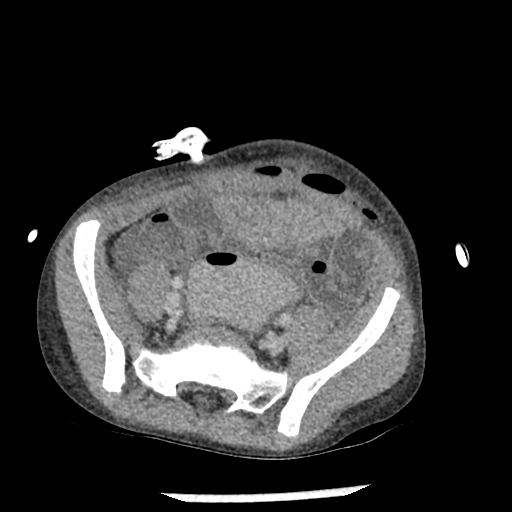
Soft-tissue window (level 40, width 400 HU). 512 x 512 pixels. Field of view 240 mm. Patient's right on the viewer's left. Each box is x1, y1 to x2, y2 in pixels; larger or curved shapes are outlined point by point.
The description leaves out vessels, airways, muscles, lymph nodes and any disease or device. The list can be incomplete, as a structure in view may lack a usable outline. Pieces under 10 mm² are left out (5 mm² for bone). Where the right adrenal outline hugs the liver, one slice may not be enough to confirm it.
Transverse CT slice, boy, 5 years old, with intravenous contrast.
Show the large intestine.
Outline [211, 249, 242, 252, 275, 267, 302, 286, 302, 296, 282, 308, 257, 333, 226, 323, 193, 325, 188, 319, 186, 281, 195, 258].
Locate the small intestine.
Outline [206, 191, 302, 197, 365, 231, 375, 244, 375, 259, 359, 306, 346, 317, 337, 317, 313, 302, 306, 288, 284, 270, 258, 255, 231, 247, 205, 247, 182, 267, 171, 268, 158, 263, 131, 271, 115, 267, 111, 250, 120, 235, 174, 200].
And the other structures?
Bones: outline [90, 220, 96, 220, 99, 223, 95, 237, 93, 261, 97, 300, 103, 316, 121, 342, 124, 352, 124, 381, 118, 392, 108, 391, 102, 385, 106, 359, 104, 339, 74, 265, 73, 250, 77, 228, 82, 222]; outline [195, 343, 217, 348, 229, 346, 265, 371, 285, 373, 287, 380, 284, 392, 261, 413, 242, 408, 228, 411, 238, 397, 231, 389, 184, 380, 175, 385, 176, 393, 170, 396, 156, 391, 137, 375, 134, 362, 142, 350, 153, 354, 170, 354]; outline [387, 287, 394, 289, 399, 297, 380, 336, 359, 357, 336, 372, 319, 387, 307, 404, 300, 419, 298, 432, 294, 436, 287, 436, 279, 431, 281, 412, 296, 384, 302, 378, 328, 366, 355, 341, 375, 313]
Skin surface: outline [269, 138, 305, 142, 344, 159, 381, 189, 405, 222, 419, 260, 425, 334, 423, 373, 415, 393, 391, 417, 321, 453, 290, 459, 238, 457, 179, 445, 138, 435, 88, 412, 55, 380, 42, 354, 38, 337, 38, 288, 46, 258, 59, 232, 84, 202, 127, 176, 145, 168, 185, 162, 199, 154, 221, 153, 231, 145]